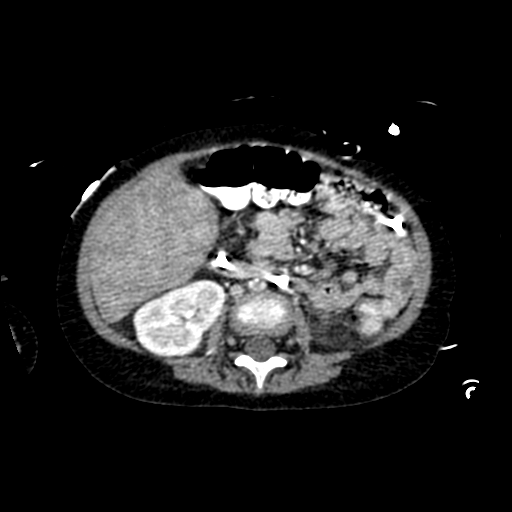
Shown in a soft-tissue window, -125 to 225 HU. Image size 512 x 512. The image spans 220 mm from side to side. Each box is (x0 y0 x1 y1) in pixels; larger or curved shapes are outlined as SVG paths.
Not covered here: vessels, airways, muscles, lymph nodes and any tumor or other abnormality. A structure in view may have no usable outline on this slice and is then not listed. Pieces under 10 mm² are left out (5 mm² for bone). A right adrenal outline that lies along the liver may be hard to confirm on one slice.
CT, axial slice, girl under 2 years old, IV and oral contrast given.
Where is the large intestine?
Outline M240 143L274 145L300 152L385 191L390 202L389 210L384 214H369L345 207L324 214L307 206L280 202L270 208L250 202L241 209H227L195 183L192 169L213 150Z; (351 296 399 341); about 20.3 cm² on this slice.
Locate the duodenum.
Outline M217 249H225L234 258L244 262L255 263L265 261L277 264L290 273L309 280L313 284V287L307 297L298 298L258 278L231 279L218 275L206 267L208 258Z; about 4.2 cm² on this slice.
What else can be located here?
- Liver: outline M166 163L174 165L181 179L212 204L218 219L217 233L192 277L147 297L121 319L106 322L98 311L89 277L92 235L101 216L115 199Z; about 24.5 cm² on this slice
- Small intestine: outline M285 207L301 210L307 216V222L293 235L294 258L292 260L271 258L250 260L246 255L244 243L250 232L249 222L252 214L257 210H277Z; outline M392 203L405 217L419 266L417 286L404 307L401 308L388 295L362 292L340 313L329 314L313 309L307 301L316 285L311 274L323 265V261L309 234L311 222L347 208L363 215L385 216L390 212Z; about 21.7 cm² on this slice
- Right kidney: outline M203 279L217 282L224 290L225 299L218 317L203 333L198 347L191 353L178 356H161L146 350L134 331V312L147 301L168 290Z; about 9.3 cm² on this slice
- Skeleton: outline M241 355L249 356L254 361L257 362H265L270 358L277 356L283 358L286 361V363L282 366H276L270 369L264 376L261 386L259 387L256 375L244 365H237L235 363L236 358Z; (238 299 283 321)
- Outer skin contour: (15 320 34 351); outline M259 123L288 125L317 134L340 149L395 173L429 203L447 235L455 269L449 328L441 351L428 370L406 388L381 399L344 407L262 411L173 406L133 399L108 388L94 378L75 356L62 333L57 315L58 263L78 202L91 184L110 167L156 142L192 130Z